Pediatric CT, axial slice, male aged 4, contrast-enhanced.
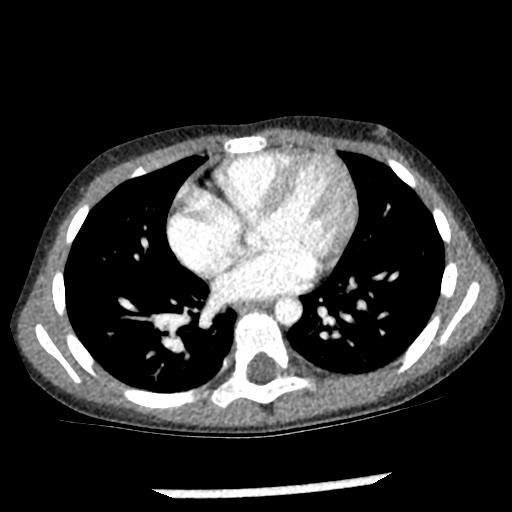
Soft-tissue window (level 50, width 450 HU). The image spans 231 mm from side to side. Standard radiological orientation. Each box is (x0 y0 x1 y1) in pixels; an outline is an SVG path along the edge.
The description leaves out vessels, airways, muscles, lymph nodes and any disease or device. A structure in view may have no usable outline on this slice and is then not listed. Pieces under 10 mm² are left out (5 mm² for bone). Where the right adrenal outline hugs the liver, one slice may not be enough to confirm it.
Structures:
[{"structure": "spinal canal", "location": ["(248 353 277 381)"]},
{"structure": "right lung", "location": ["outline M193 156L201 157L203 162L181 182L169 204L165 239L177 262L207 287V293L204 297L189 295L195 302H200L199 306L182 301L179 311L151 312L143 311L128 297L117 293V302L129 313L118 317L149 324L158 333L159 343L169 353L182 355L181 371L192 357L181 333L187 336L198 328L214 336L218 331L213 327L214 321L229 310L235 313L231 324V344L218 369L201 383L179 389L164 386L159 390L153 386L131 385L113 375L88 350L74 330L66 305V263L84 221L113 190L129 180Z with a hole M142 233L146 234L152 247L145 254L139 244Z with a hole M161 361L165 365L157 382L144 375L153 372Z"]},
{"structure": "left lung", "location": ["outline M344 153L366 156L386 166L408 186L431 215L443 246L439 292L425 324L400 352L365 371L350 367L347 371H340L327 364L318 365L293 347L288 338L290 329L304 315L301 298L317 290L330 277L358 225V190L343 159Z with a hole M399 267L400 276L387 286L361 276L367 271L377 273L388 269L391 272Z with a hole M351 275H355L360 284V296L367 301L371 317L354 308L357 298L354 293L347 296L337 294L340 290L337 283H345Z with a hole M320 295L334 314L343 309L354 316L358 322L355 326L341 320L339 323L341 331L357 348H351L344 340L330 345L321 340L316 331L306 335L317 322L315 306Z with a hole M383 309H389L392 315L375 322L372 317Z"]},
{"structure": "heart", "location": ["outline M284 147L325 152L345 166L353 185L357 221L333 267L308 291L283 297L226 301L177 259L168 239L170 208L188 178L213 158L228 153L246 154Z"]},
{"structure": "esophagus", "location": ["(236 300 273 313)"]},
{"structure": "bones", "location": ["outline M38 324H40L45 330L49 338L64 359L75 372L80 380L78 382L74 381L61 363L46 351L41 345L37 338L35 330Z", "(52 272 64 314)", "(66 205 88 242)", "outline M70 334L79 341L91 357V368L94 375L84 369L70 351L67 343V336Z", "(124 390 193 408)", "(132 167 145 176)", "outline M254 312L263 313L275 321L285 348L287 364L282 367L264 351H259L246 366V379L256 385H265L278 377L292 376L307 380L310 385L284 392L265 403L239 397L222 407L214 403L211 397L233 376L236 367L235 354L238 349L236 328L245 315Z", "(225 136 265 153)", "(389 160 415 186)", "outline M436 316L438 317L439 322L433 339L424 352L409 367L399 372L404 363L406 353L410 346Z", "(433 209 450 241)", "outline M473 282H476L479 286L474 303L455 325L446 341L441 344L440 338L442 334L460 307L466 296L467 291Z", "(441 263 457 297)"]},
{"structure": "skin surface", "location": ["outline M296 115L343 118L385 127L421 152L445 178L467 211L504 286L499 316L476 350L441 381L400 405L352 419L272 434H187L124 425L79 413L46 392L33 378L21 355L14 336L13 315L43 230L73 179L107 150L155 132L191 125L240 124Z"]}]